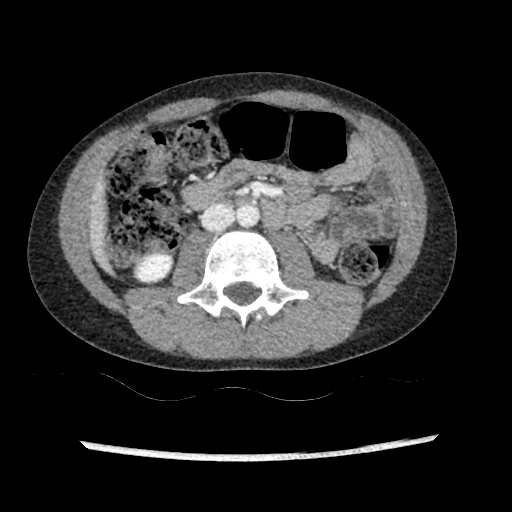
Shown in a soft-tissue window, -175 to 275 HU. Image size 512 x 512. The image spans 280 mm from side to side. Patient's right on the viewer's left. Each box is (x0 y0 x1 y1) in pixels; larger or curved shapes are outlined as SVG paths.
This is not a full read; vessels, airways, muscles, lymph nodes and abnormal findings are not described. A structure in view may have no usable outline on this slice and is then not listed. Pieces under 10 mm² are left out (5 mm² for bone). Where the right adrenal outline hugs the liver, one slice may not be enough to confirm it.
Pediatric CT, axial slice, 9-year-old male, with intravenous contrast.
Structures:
- Liver: outline M101 171L103 172L106 214V227L103 238V248L111 267V275L106 272L96 261L89 240L88 220L90 203L95 181Z
- Duodenum: (217 191 254 206)
- Small intestine: outline M352 131L360 132L367 139L393 186L399 205V228L397 235L390 240L344 244L329 265L321 264L314 257L289 223L280 229L263 227L259 200L261 196L274 199L283 194L285 181L279 175H257L225 189L198 213L188 207L179 194L187 185L213 178L224 164L234 158L281 164L303 173L324 172L348 160Z
- Large intestine: outline M243 100L267 102L287 110L311 109L342 115L347 125V159L321 171L298 169L285 156L247 160L232 154L225 161L189 170L170 163L165 169L167 185L189 219V229L175 252L152 251L138 257L127 269L114 267L105 248L108 223L119 209L118 201L107 192L106 173L112 156L125 144L144 138L157 129L164 131L170 142L183 122L202 116L215 120Z; (337 243 392 285)
- Right kidney: (134 253 172 282)
- Bones: outline M230 232L262 237L273 250L282 283L293 290L305 291L307 296L288 300L273 314L259 307L251 311L243 322L239 314L228 307H223L214 315L195 302H180L178 298L181 295L202 282L206 259L214 242Z with a hole M243 280L250 281L262 292L252 303L240 306L231 301L222 290L230 283Z
- Skin surface: outline M242 72L293 74L349 90L391 113L420 140L443 178L455 220V260L443 295L433 310L397 341L346 361L309 369H165L117 357L85 342L61 325L46 309L28 268L30 225L48 179L82 138L132 104L184 82Z